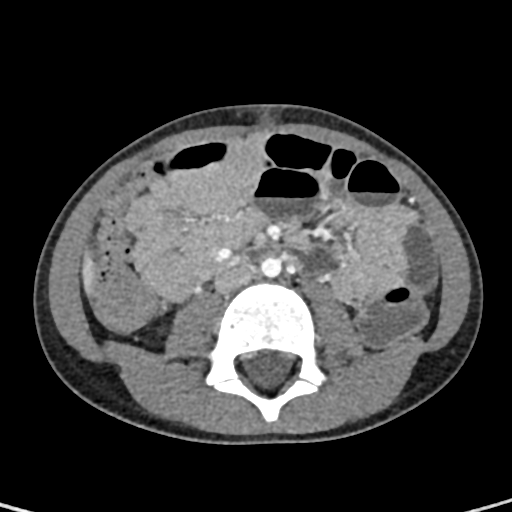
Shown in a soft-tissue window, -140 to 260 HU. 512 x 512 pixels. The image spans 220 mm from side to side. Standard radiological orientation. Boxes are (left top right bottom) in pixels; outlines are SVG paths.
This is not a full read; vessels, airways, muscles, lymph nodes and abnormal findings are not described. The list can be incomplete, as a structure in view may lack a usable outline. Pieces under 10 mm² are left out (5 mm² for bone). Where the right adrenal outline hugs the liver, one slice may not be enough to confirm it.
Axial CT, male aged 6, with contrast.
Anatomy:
Liver: (83 249 92 297). The large bowel is at outline M160 156L164 158L167 173L153 177L124 212L133 251L129 265L157 293L159 303L142 327L120 334L105 327L92 308L95 277L92 241L105 215L102 206L106 199L138 166Z; outline M413 221L422 222L429 228L437 249V279L434 287L423 298L429 309V317L416 332L390 345L373 348L360 337L357 313L367 300L400 282L402 268L399 239L404 227Z. Small bowel: outline M262 131L291 132L342 146L359 155L375 158L392 171L401 187V202L418 213L403 225L398 235L400 277L396 283L364 299L344 301L333 292L330 274L304 277L286 253L248 261L228 246H223L213 258L225 265L196 284L183 301L165 299L140 274L135 264L136 240L128 228L126 214L133 201L148 192L154 179L169 173L166 156L193 143Z. Bone: outline M259 285L282 286L305 304L313 326L314 363L324 377L315 391L285 402L272 421H267L247 398L220 391L206 381L213 365L211 353L218 342L220 324L228 306L246 288Z with a hole M262 348L295 353L302 358L301 378L271 400L251 392L238 379L233 367V359L239 353Z. Body surface (skin) at outline M242 104H291L318 108L370 130L415 162L436 183L453 205L471 238L481 271L483 294L481 320L473 346L461 367L440 390L382 425L347 437L305 443L226 445L177 439L131 425L93 407L60 379L42 349L33 309L36 269L52 225L77 188L108 158L151 130L194 112Z.